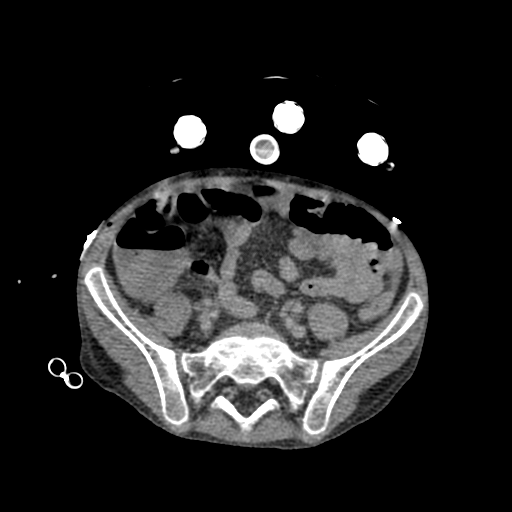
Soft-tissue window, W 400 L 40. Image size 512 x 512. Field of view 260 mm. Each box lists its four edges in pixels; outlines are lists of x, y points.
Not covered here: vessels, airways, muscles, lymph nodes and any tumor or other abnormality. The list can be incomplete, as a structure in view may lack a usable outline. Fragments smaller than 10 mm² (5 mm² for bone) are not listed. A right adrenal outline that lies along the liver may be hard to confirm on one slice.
CT, axial slice, boy, 6 years old, with intravenous contrast.
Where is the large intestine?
Outline (151, 197) (158, 197) (161, 212) (185, 229) (190, 253) (173, 285) (154, 301) (145, 303) (128, 297) (124, 292) (113, 264) (111, 248) (114, 237) (132, 211); left=250, top=183, right=277, bottom=195; outline (294, 193) (309, 194) (362, 206) (383, 223) (394, 240) (393, 247) (390, 250) (384, 250) (342, 235) (313, 233) (291, 223) (287, 220) (285, 212) (288, 200); left=357, top=290, right=394, bottom=324.
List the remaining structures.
- Small intestine: outline (214, 184) (242, 186) (257, 198) (275, 196) (280, 190) (287, 193) (283, 213) (265, 212) (237, 248) (231, 282) (243, 298) (257, 306) (258, 313) (252, 317) (231, 316) (219, 304) (216, 293) (189, 275) (190, 266) (198, 257) (213, 266) (223, 260) (225, 241) (221, 231) (215, 227) (189, 228) (162, 210) (160, 195) (163, 192); outline (295, 227) (313, 235) (341, 237) (353, 243) (369, 245) (380, 252) (399, 250) (403, 260) (397, 285) (358, 302) (337, 296) (317, 296) (301, 292) (299, 285) (304, 278) (333, 276) (335, 272) (328, 261) (316, 256) (303, 259) (291, 252) (288, 242)
- Bones: outline (94, 266) (101, 269) (113, 298) (131, 324) (149, 340) (174, 353) (175, 369) (189, 412) (187, 420) (183, 423) (172, 425) (167, 421) (161, 399) (158, 398) (159, 390) (146, 357) (137, 345) (103, 312) (91, 294) (85, 278) (88, 271); outline (235, 336) (252, 340) (258, 337) (272, 338) (285, 344) (294, 354) (317, 363) (313, 380) (303, 384) (302, 402) (296, 409) (291, 406) (278, 381) (269, 375) (251, 383) (239, 382) (225, 374) (200, 399) (192, 397) (181, 362) (182, 355) (185, 352) (203, 352) (213, 343); outline (219, 396) (225, 398) (244, 418) (249, 417) (269, 399) (274, 400) (276, 404) (274, 404) (271, 409) (268, 409) (259, 416) (251, 424) (251, 428) (249, 430) (242, 431) (235, 418) (229, 413) (226, 413) (224, 410) (220, 409) (212, 409) (213, 402); outline (411, 291) (418, 294) (422, 303) (413, 322) (402, 334) (368, 356) (352, 372) (331, 408) (325, 432) (310, 433) (307, 431) (304, 428) (304, 417) (320, 384) (324, 364) (327, 361) (353, 355) (378, 337) (395, 317)
- Skin surface: outline (238, 166) (253, 175) (263, 173) (274, 178) (294, 175) (336, 190) (340, 188) (377, 207) (390, 218) (396, 216) (402, 221) (398, 227) (412, 243) (423, 265) (428, 290) (427, 325) (412, 374) (382, 410) (318, 445) (276, 449) (180, 437) (158, 427) (89, 379) (79, 366) (76, 284) (80, 256) (89, 235) (121, 206) (161, 180) (189, 170)